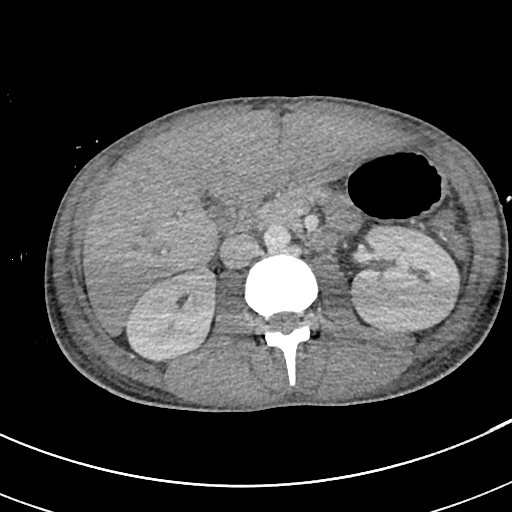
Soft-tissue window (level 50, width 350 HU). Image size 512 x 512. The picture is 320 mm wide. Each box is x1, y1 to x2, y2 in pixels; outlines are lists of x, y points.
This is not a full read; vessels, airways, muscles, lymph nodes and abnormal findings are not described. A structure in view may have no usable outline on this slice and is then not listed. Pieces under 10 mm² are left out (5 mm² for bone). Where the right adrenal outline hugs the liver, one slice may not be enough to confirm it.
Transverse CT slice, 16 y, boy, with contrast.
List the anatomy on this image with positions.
The liver is at outline [248, 111, 323, 114, 367, 120, 406, 130, 414, 141, 406, 147, 368, 157, 335, 180, 302, 183, 255, 203, 235, 205, 203, 193, 200, 196, 201, 206, 218, 237, 213, 255, 203, 266, 173, 273, 148, 287, 131, 306, 119, 333, 111, 335, 100, 324, 92, 307, 83, 248, 94, 206, 112, 168, 129, 150, 172, 128, 209, 116]. The right kidney is at outline [197, 269, 210, 271, 215, 282, 214, 308, 204, 340, 193, 350, 162, 361, 138, 354, 132, 348, 126, 331, 134, 306, 156, 284]. Gallbladder: outline [214, 204, 224, 204, 234, 210, 236, 217, 235, 223, 231, 229, 221, 231, 214, 226, 208, 215, 209, 208]. Pancreas: outline [308, 184, 328, 186, 332, 190, 332, 195, 325, 203, 312, 206, 306, 214, 300, 217, 304, 226, 301, 231, 294, 232, 286, 225, 271, 224, 254, 215, 254, 212, 265, 203]. The small intestine is at outline [334, 185, 341, 189, 348, 205, 362, 218, 361, 225, 357, 231, 338, 246, 318, 252, 309, 252, 304, 247, 304, 240, 306, 236, 324, 224, 325, 215, 322, 208, 332, 199, 334, 195]. Stomach at outline [404, 150, 419, 151, 437, 166, 446, 186, 442, 204, 426, 217, 410, 222, 377, 221, 358, 212, 346, 197, 346, 176, 366, 160]. The left kidney is at outline [376, 226, 403, 227, 423, 234, 450, 258, 458, 273, 459, 289, 450, 313, 443, 320, 411, 331, 388, 332, 373, 327, 359, 315, 351, 298, 354, 278, 364, 270, 384, 271, 398, 264, 395, 260, 382, 258, 368, 244, 366, 234]. The large intestine is at outline [441, 209, 452, 210, 455, 213, 455, 229, 464, 237, 469, 251, 469, 257, 466, 261, 458, 260, 441, 238, 430, 229, 429, 226, 432, 218]. Bones at outline [280, 254, 293, 256, 310, 269, 315, 279, 317, 292, 314, 300, 299, 312, 283, 310, 266, 317, 253, 309, 246, 301, 246, 281, 254, 265, 265, 258]; outline [306, 325, 309, 328, 309, 337, 306, 340, 300, 341, 296, 346, 295, 382, 291, 385, 289, 381, 286, 360, 283, 351, 277, 346, 269, 346, 267, 344, 265, 335, 266, 332, 279, 332, 284, 335, 287, 335, 295, 329]. The skin surface is at outline [308, 95, 362, 100, 415, 116, 454, 138, 481, 165, 503, 200, 502, 214, 510, 240, 501, 304, 480, 345, 459, 366, 431, 385, 399, 397, 352, 405, 293, 405, 227, 412, 171, 409, 124, 399, 83, 375, 67, 359, 52, 335, 44, 295, 44, 266, 50, 231, 60, 202, 78, 172, 96, 154, 122, 136, 180, 108, 243, 96].